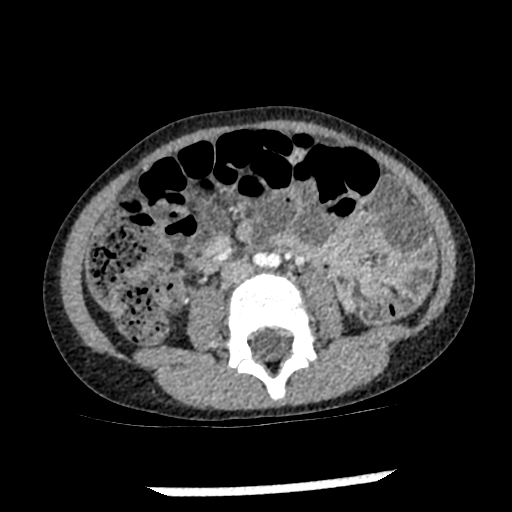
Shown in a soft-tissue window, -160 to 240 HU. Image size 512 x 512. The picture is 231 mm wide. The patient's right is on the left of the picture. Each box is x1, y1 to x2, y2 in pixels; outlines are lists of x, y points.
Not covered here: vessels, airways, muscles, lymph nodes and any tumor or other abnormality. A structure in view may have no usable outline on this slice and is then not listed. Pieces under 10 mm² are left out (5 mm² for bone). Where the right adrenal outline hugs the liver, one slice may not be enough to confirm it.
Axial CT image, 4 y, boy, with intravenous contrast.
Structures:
Small intestine at outline [245, 126, 315, 136, 303, 155, 303, 161, 314, 180, 317, 200, 323, 206, 350, 192, 342, 175, 341, 152, 337, 143, 364, 148, 412, 190, 429, 217, 438, 249, 433, 287, 416, 311, 402, 315, 393, 301, 364, 297, 355, 313, 351, 314, 342, 305, 329, 275, 313, 267, 293, 249, 252, 248, 231, 240, 219, 241, 189, 254, 179, 254, 170, 248, 136, 184, 137, 175, 158, 157, 184, 144]. The large intestine is at outline [128, 186, 140, 195, 190, 290, 188, 302, 171, 318, 166, 338, 153, 346, 130, 342, 94, 301, 84, 278, 84, 259, 90, 236, 112, 200]; x1=305 y1=144 x2=347 y2=203; x1=358 y1=299 x2=399 y2=326. Bones at outline [261, 274, 283, 277, 298, 291, 301, 300, 299, 307, 307, 316, 313, 339, 312, 349, 316, 356, 307, 361, 306, 367, 294, 370, 286, 378, 284, 394, 276, 399, 258, 377, 239, 372, 236, 367, 229, 365, 231, 332, 228, 323, 232, 295, 246, 280] with a hole [264, 325, 284, 327, 294, 335, 293, 354, 275, 378, 268, 376, 253, 361, 246, 342, 252, 331]. The skin surface is at outline [272, 106, 306, 108, 342, 119, 404, 154, 437, 184, 461, 219, 473, 253, 473, 294, 463, 323, 446, 348, 418, 373, 377, 396, 336, 409, 285, 417, 192, 421, 131, 409, 106, 399, 70, 368, 58, 350, 46, 320, 44, 272, 60, 226, 88, 187, 117, 159, 156, 130, 199, 114].